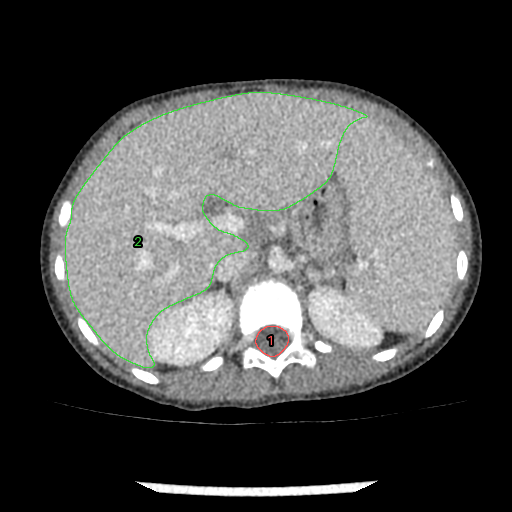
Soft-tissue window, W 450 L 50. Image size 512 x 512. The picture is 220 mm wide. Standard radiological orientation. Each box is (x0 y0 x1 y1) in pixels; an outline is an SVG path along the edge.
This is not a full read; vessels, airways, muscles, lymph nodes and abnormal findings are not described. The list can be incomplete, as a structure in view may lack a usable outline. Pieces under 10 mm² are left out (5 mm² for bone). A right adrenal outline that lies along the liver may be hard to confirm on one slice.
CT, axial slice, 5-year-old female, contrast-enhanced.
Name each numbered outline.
1: spinal canal
2: liver
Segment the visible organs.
The liver is at outline M248 92L312 98L345 106L367 116L351 123L343 133L327 181L289 207L257 210L238 207L213 194L205 197L202 210L209 221L219 230L244 240L248 247L223 257L215 266L205 290L170 305L155 317L146 335L154 365L142 367L132 363L117 355L100 339L72 301L65 261V235L73 201L113 146L136 127L179 108Z. The right kidney is at outline M216 290H224L229 294L235 310L231 328L224 341L192 365L176 366L157 361L150 350L149 333L158 317L182 302Z. The gallbladder is at (204 196 225 216). Spinal canal: (255 326 288 356). Stomach at outline M332 180L338 184L347 199L346 231L349 251L341 262L330 267H320L295 246L290 232L289 214L295 205Z. The left kidney is at outline M317 286H326L343 292L360 312L380 328V342L369 348L355 347L336 341L317 331L307 308L308 296Z. Spleen at outline M368 119L378 120L387 126L424 168L439 189L451 219L454 241L451 285L429 323L417 332H399L380 325L351 300L346 289L348 277L365 274L372 262L356 252L350 238V203L338 178V155L347 131L357 122Z. Bones at (54 255 64 279); (58 202 71 226); (78 318 98 344); (132 368 158 383); (202 356 222 371); outline M271 279L284 284L297 297L302 317L300 329L302 346L315 358L313 366L299 362L289 363L277 377L260 367H244V352L248 348H253L275 360L293 340L289 330L274 323L267 324L257 329L252 338L248 339L240 327V305L246 291L250 286Z; (315 341 331 352); (373 349 396 361); (425 310 443 337); (451 195 463 221); (456 251 467 279). The skin surface is at outline M272 78L332 81L369 91L403 110L435 140L465 184L479 223L481 265L473 300L456 331L431 358L409 373L365 391L335 398L243 409L187 411L156 403L96 372L60 328L48 302L41 272V237L48 207L81 148L105 121L122 108L142 98L182 87Z.